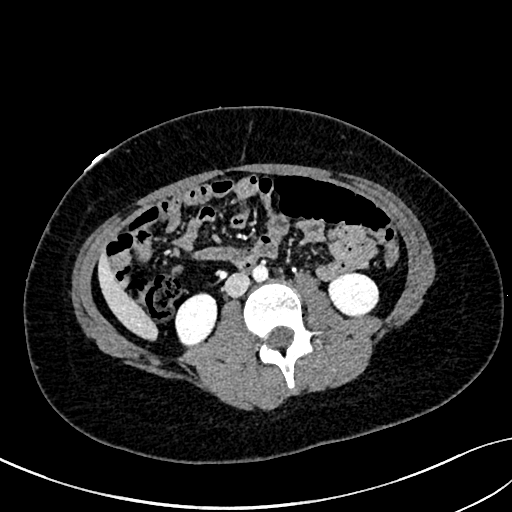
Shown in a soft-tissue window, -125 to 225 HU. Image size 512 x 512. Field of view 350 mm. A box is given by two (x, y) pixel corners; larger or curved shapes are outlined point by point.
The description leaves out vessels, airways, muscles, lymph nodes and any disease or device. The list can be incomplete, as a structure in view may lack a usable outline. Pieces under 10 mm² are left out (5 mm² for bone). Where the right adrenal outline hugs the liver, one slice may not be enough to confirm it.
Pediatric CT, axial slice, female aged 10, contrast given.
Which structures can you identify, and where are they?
[{"structure": "liver", "location": ["outline (102, 253) (113, 279) (156, 326) (157, 336) (154, 340) (146, 339) (130, 330) (110, 309) (102, 292) (98, 275) (98, 263)"]},
{"structure": "small intestine", "location": ["outline (248, 174) (271, 178) (271, 205) (277, 214) (290, 221) (288, 232) (277, 246) (276, 259) (259, 257) (245, 274) (225, 259) (193, 256) (194, 252) (207, 246) (249, 246) (267, 230) (267, 213) (256, 194) (245, 201) (249, 208) (245, 226) (234, 228) (230, 225) (230, 219) (239, 209) (236, 195) (230, 191) (209, 201) (216, 217) (200, 226) (193, 249) (185, 251) (170, 241) (186, 229) (188, 219) (200, 208) (198, 204) (185, 205) (181, 209) (181, 222) (169, 234) (165, 232) (163, 221) (154, 223) (149, 228) (153, 233) (150, 260) (141, 262) (132, 253) (130, 275) (125, 284) (116, 279) (104, 249) (141, 212) (174, 193) (213, 180) (237, 181)", "(170, 264)-(184, 275)", "outline (306, 221) (317, 221) (328, 226) (356, 228) (375, 243) (379, 254) (364, 269) (341, 271) (324, 281) (317, 276) (315, 270) (333, 256) (324, 241) (301, 244) (303, 233) (296, 222)"]},
{"structure": "large intestine", "location": ["(126, 273)-(182, 325)", "outline (284, 174) (305, 175) (331, 182) (353, 190) (379, 205) (391, 217) (397, 233) (399, 254) (394, 266) (386, 267) (384, 250) (357, 226) (329, 224) (320, 219) (293, 218) (281, 213) (273, 182) (277, 176)"]},
{"structure": "right kidney", "location": ["(175, 292)-(217, 346)"]},
{"structure": "left kidney", "location": ["(328, 273)-(379, 316)"]},
{"structure": "bones", "location": ["outline (268, 284) (284, 285) (297, 296) (302, 325) (311, 334) (309, 337) (311, 350) (298, 357) (294, 362) (294, 385) (291, 388) (276, 364) (262, 360) (260, 349) (265, 345) (268, 349) (277, 351) (284, 358) (294, 339) (294, 331) (288, 326) (277, 325) (261, 337) (248, 328) (244, 319) (244, 308) (249, 296)"]},
{"structure": "skin surface", "location": ["outline (224, 106) (296, 108) (357, 126) (425, 170) (464, 207) (483, 233) (497, 262) (503, 290) (503, 321) (493, 355) (462, 391) (423, 415) (358, 437) (262, 461) (195, 466) (143, 457) (99, 443) (69, 424) (50, 405) (36, 381) (28, 356) (24, 290) (32, 258) (54, 210) (85, 169) (107, 150) (162, 122)"]}]